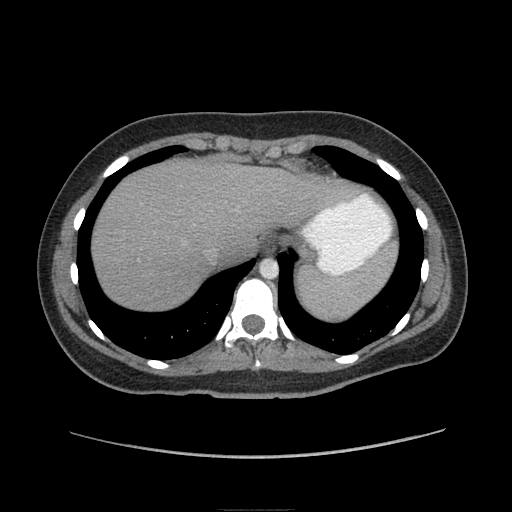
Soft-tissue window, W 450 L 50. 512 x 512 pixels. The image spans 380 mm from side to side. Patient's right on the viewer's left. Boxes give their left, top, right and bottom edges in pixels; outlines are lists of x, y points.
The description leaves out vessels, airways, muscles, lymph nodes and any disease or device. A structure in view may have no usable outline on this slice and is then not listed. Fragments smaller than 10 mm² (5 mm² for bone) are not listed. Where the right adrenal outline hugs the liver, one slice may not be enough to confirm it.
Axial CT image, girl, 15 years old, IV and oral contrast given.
Anatomy:
The spinal canal is at left=243, top=315, right=263, bottom=334. Right lung at outline (168, 146) (182, 149) (124, 175) (97, 211) (89, 235) (89, 257) (102, 293) (120, 308) (160, 314) (189, 302) (213, 276) (246, 262) (252, 261) (253, 264) (236, 284) (221, 324) (204, 345) (180, 357) (152, 359) (115, 343) (90, 316) (78, 280) (78, 231) (88, 207) (109, 176) (129, 162). Left lung: outline (317, 146) (346, 150) (378, 166) (390, 176) (411, 205) (423, 238) (419, 283) (407, 310) (385, 334) (350, 353) (335, 353) (309, 343) (288, 326) (278, 305) (278, 255) (282, 252) (294, 254) (291, 285) (300, 307) (320, 322) (341, 324) (368, 305) (389, 282) (400, 255) (400, 227) (394, 210) (375, 187) (341, 175) (329, 161) (315, 152). Esophagus: left=253, top=263, right=258, bottom=271. The liver is at outline (179, 157) (212, 157) (270, 166) (316, 178) (339, 178) (361, 187) (344, 199) (317, 209) (293, 228) (273, 227) (261, 232) (257, 237) (257, 248) (250, 258) (210, 273) (176, 307) (139, 311) (115, 302) (104, 292) (92, 255) (94, 227) (107, 198) (124, 178) (148, 166). Spleen at outline (389, 242) (397, 243) (397, 254) (392, 271) (383, 286) (353, 314) (339, 320) (325, 320) (311, 313) (301, 303) (295, 287) (296, 272) (301, 266) (309, 265) (327, 278) (344, 277) (360, 269). Stomach: outline (365, 188) (374, 190) (390, 208) (394, 219) (394, 233) (354, 270) (342, 275) (328, 275) (317, 266) (317, 251) (304, 243) (297, 233) (314, 215). Bones: left=70, top=264, right=77, bottom=283; left=73, top=208, right=84, bottom=229; left=89, top=321, right=103, bottom=339; outline (124, 156) (127, 157) (127, 161) (118, 169) (105, 176) (104, 173) (108, 167) (117, 159); left=148, top=360, right=167, bottom=368; outline (252, 279) (260, 280) (269, 288) (272, 294) (272, 308) (274, 313) (278, 318) (283, 320) (292, 338) (284, 334) (278, 321) (276, 326) (277, 336) (274, 339) (262, 337) (255, 340) (253, 338) (238, 337) (228, 340) (228, 347) (226, 345) (225, 334) (219, 339) (216, 337) (226, 318) (232, 317) (231, 313) (239, 288) (243, 283) with a hole (252, 313) (261, 316) (265, 322) (263, 329) (254, 336) (246, 333) (241, 326) (242, 318); left=336, top=354, right=357, bottom=363; outline (378, 160) (382, 160) (390, 165) (399, 174) (399, 178) (397, 179) (387, 173) (380, 166) (377, 161); left=393, top=314, right=409, bottom=334; left=416, top=209, right=427, bottom=228; left=421, top=260, right=428, bottom=281. Skin surface at outline (291, 110) (342, 112) (369, 120) (402, 140) (434, 173) (459, 222) (467, 264) (465, 308) (449, 344) (422, 363) (306, 397) (235, 399) (201, 393) (129, 393) (104, 385) (84, 373) (65, 353) (50, 328) (40, 300) (37, 274) (38, 248) (46, 219) (74, 168) (107, 136) (144, 118) (182, 112).